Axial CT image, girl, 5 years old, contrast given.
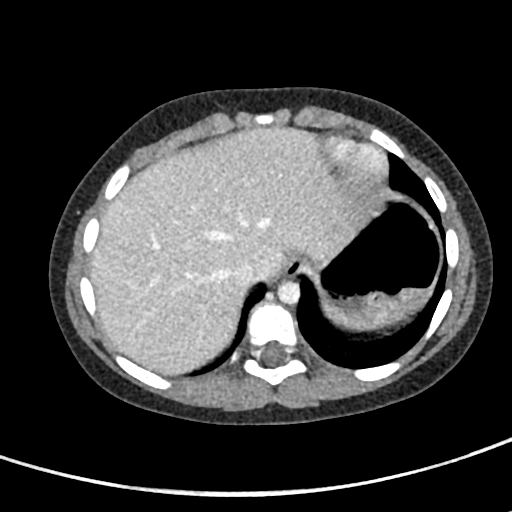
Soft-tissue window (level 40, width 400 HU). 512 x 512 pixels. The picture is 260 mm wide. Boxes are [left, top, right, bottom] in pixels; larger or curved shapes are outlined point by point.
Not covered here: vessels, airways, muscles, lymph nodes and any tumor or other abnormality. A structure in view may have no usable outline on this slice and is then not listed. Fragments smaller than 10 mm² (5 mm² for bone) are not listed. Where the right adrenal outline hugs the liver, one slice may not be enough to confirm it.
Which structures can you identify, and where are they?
| Organ or tissue | Where |
|---|---|
| Liver | outline 268,126 314,133 319,149 337,180 360,194 381,197 382,205 321,261 314,262 299,252 288,251 277,277 258,280 246,290 235,333 208,360 173,376 160,375 141,367 112,343 97,314 90,267 106,211 133,176 160,158 196,144 |
| Right lung | [245, 291, 262, 309] |
| Spinal canal | [262, 340, 287, 366] |
| Esophagus | [284, 256, 305, 276] |
| Left lung | outline 441,280 442,289 439,298 423,332 402,353 384,363 365,367 335,363 320,354 300,328 298,307 305,287 311,293 315,318 319,325 329,333 332,340 338,342 343,351 342,356 346,358 348,346 365,347 383,340 397,338 402,331 420,317 434,297; outline 391,156 398,158 421,181 431,201 437,209 437,220 426,207 412,194 398,187 394,187 392,185 390,180 |
| Stomach | outline 398,195 414,200 439,232 443,262 437,282 425,298 383,315 345,312 318,291 316,273 323,262 |
| Heart | outline 329,134 349,136 374,144 384,151 389,174 387,182 381,190 376,193 365,193 348,186 337,176 320,143 |
| Spleen | outline 322,301 327,302 336,310 348,316 370,319 382,318 410,306 419,306 419,308 415,313 392,324 375,329 353,330 333,323 324,313 321,306 |
| Skeleton | [80, 280, 95, 311]; [84, 220, 97, 249]; [106, 168, 127, 197]; outline 121,358 126,359 135,365 158,376 166,382 166,386 163,388 155,387 134,377 120,365 119,360; outline 251,360 254,361 260,367 265,369 277,368 292,361 297,361 303,365 303,369 299,372 287,376 277,383 271,383 261,377 254,375 247,370 246,364 248,361; [250, 305, 295, 344]; [259, 116, 269, 123]; [357, 364, 396, 380]; [372, 131, 400, 154]; [426, 180, 445, 208]; [430, 292, 451, 331]; [446, 231, 457, 263] |
| Outer skin contour | outline 267,87 321,87 366,96 406,116 442,148 475,198 489,235 492,287 481,326 462,358 437,382 407,399 354,415 280,425 224,425 180,419 127,403 88,375 72,353 56,320 50,298 49,262 62,213 77,185 106,149 154,108 198,92 |